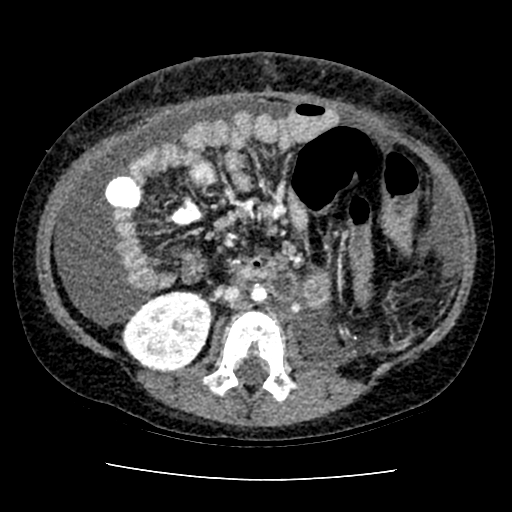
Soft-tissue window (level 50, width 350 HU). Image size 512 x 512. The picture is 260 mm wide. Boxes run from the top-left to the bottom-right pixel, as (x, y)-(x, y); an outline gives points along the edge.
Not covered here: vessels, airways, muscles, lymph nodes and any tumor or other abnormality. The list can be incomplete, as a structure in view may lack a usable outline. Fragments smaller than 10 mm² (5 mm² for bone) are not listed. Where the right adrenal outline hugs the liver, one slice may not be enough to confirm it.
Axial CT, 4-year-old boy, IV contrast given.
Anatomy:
- Small intestine: outline (299, 101) (328, 106) (337, 112) (339, 120) (294, 144) (284, 153) (278, 151) (275, 142) (250, 141) (246, 149) (255, 179) (255, 188) (251, 192) (240, 194) (231, 185) (223, 163) (224, 147) (205, 151) (218, 174) (218, 181) (212, 186) (193, 187) (183, 167) (160, 172) (147, 182) (140, 204) (132, 210) (139, 243) (151, 258) (156, 275) (170, 270) (177, 274) (177, 278) (164, 290) (133, 289) (114, 251) (115, 227) (110, 204) (104, 197) (106, 184) (115, 176) (125, 174) (130, 163) (143, 150) (158, 142) (179, 140) (196, 122) (228, 119) (244, 108) (256, 115) (269, 112) (281, 118); (171, 195)-(205, 227); (287, 188)-(308, 234); (300, 263)-(332, 311)
- Right kidney: outline (176, 291) (194, 292) (206, 301) (211, 313) (207, 336) (199, 352) (183, 367) (170, 371) (152, 369) (129, 353) (124, 346) (123, 331) (144, 304) (157, 296)
- Large intestine: (177, 245)-(208, 285); outline (338, 124) (357, 126) (367, 132) (377, 149) (377, 163) (368, 178) (349, 186) (325, 213) (313, 215) (305, 210) (290, 187) (290, 169) (303, 143); outline (356, 194) (366, 197) (372, 209) (371, 229) (374, 269) (370, 303) (367, 309) (360, 307) (356, 303) (348, 257) (347, 206) (349, 200); outline (390, 150) (409, 156) (420, 174) (421, 195) (415, 221) (413, 251) (409, 260) (388, 242) (380, 224) (380, 170) (382, 160)
- Duodenum: (233, 253)-(300, 305)
- Spinal canal: (240, 359)-(262, 383)
- Bones: outline (248, 312) (266, 315) (275, 321) (279, 329) (283, 346) (284, 372) (294, 385) (281, 400) (274, 397) (263, 386) (270, 374) (269, 364) (259, 355) (246, 355) (236, 361) (232, 371) (238, 382) (222, 394) (211, 389) (213, 384) (210, 381) (204, 381) (205, 377) (213, 374) (220, 367) (232, 324)
- Skin surface: outline (257, 51) (338, 62) (395, 86) (420, 103) (446, 128) (479, 180) (489, 209) (494, 244) (493, 282) (487, 310) (471, 352) (456, 377) (439, 395) (420, 407) (364, 427) (306, 439) (239, 441) (193, 437) (159, 429) (70, 391) (45, 369) (28, 342) (14, 292) (14, 232) (28, 185) (52, 144) (90, 107) (146, 74) (197, 57)